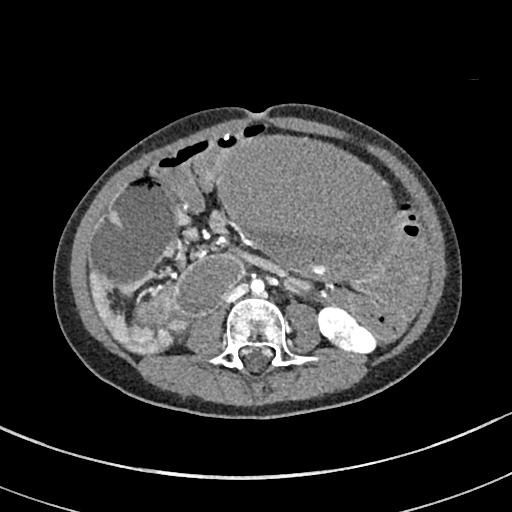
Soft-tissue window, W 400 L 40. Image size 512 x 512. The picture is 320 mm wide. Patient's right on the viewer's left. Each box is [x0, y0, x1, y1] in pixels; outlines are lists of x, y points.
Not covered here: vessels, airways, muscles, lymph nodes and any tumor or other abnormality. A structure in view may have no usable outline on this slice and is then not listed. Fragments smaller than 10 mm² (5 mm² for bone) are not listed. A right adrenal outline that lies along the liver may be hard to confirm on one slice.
Axial CT image, 9 y, female, contrast given.
On this slice:
The small intestine is at outline 138,176 147,176 162,185 179,209 192,219 199,239 192,242 181,237 176,254 162,259 157,275 144,283 132,297 119,289 109,292 110,307 116,314 123,315 128,326 133,323 133,309 155,298 164,286 173,285 189,264 225,253 238,258 245,267 239,281 216,310 194,320 171,347 153,355 131,353 108,334 96,310 87,275 88,239 95,221 109,201; [209, 209, 227, 234]; outline 229,245 236,245 254,256 279,266 293,276 311,282 313,284 311,292 307,295 300,295 288,291 284,288 283,281 279,277 232,252 227,247. The large intestine is at outline 259,122 265,122 267,125 263,132 237,143 221,158 212,190 205,196 204,210 200,214 193,214 182,207 169,189 148,172 152,163 178,148 209,136; outline 405,203 415,207 425,232 431,266 430,282 411,324 397,339 384,344 350,311 328,303 326,296 331,289 369,278 380,268 396,240 398,207. Stomach: outline 259,136 287,136 322,142 353,156 382,178 391,194 397,223 391,245 374,272 342,282 308,277 267,255 228,214 219,195 220,165 235,147. Left kidney: [318, 307, 376, 353]. Bones at outline 252,298 265,300 278,309 283,323 286,323 289,329 284,331 284,336 286,347 290,353 316,359 275,366 272,364 272,360 276,351 272,346 265,343 261,345 246,343 237,350 237,355 242,363 240,369 228,367 221,362 212,362 211,360 222,354 228,345 228,317 232,309 238,303. The skin surface is at outline 286,103 321,106 370,126 401,147 429,178 453,224 461,261 461,299 450,333 415,369 383,391 348,405 290,417 223,419 195,415 140,401 106,383 72,349 60,327 54,305 54,261 70,216 93,184 120,156 167,124 210,108 232,106 259,111.